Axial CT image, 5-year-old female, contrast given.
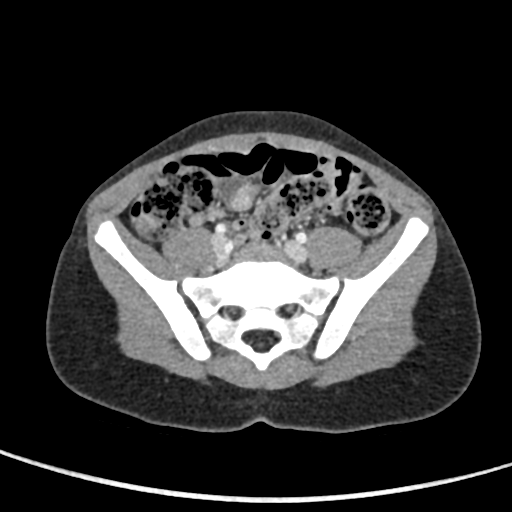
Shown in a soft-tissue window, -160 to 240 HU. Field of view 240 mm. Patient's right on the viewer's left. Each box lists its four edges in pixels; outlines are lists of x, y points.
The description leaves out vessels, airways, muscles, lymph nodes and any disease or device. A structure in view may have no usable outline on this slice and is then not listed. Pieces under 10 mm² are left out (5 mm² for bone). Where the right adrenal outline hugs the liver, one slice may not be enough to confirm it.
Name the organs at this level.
Small intestine and large intestine.
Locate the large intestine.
Outline (172, 160) (206, 172) (215, 183) (217, 194) (204, 214) (193, 214) (174, 236) (160, 242) (146, 241) (136, 233) (128, 214) (128, 207) (152, 182) (160, 168); outline (323, 154) (349, 158) (377, 183) (391, 207) (387, 227) (373, 236) (355, 231) (346, 222) (344, 202) (333, 199) (295, 219) (269, 241) (239, 245) (233, 236) (233, 222) (249, 217) (287, 179) (313, 172); about 26.4 cm² on this slice.
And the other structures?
Small intestine: outline (261, 141) (311, 151) (317, 155) (317, 163) (307, 173) (290, 175) (272, 188) (262, 187) (253, 204) (245, 211) (231, 209) (223, 202) (218, 184) (207, 170) (179, 161) (180, 157) (193, 152) (246, 150); left=320, top=200, right=342, bottom=215; about 11.3 cm² on this slice
Skeleton: outline (106, 221) (112, 223) (130, 253) (148, 271) (160, 279) (176, 282) (176, 291) (193, 316) (209, 351) (207, 358) (196, 359) (184, 348) (162, 311) (148, 293) (95, 240) (100, 225); outline (244, 261) (277, 261) (309, 278) (324, 280) (336, 277) (338, 280) (337, 291) (319, 315) (307, 311) (298, 302) (283, 303) (275, 308) (275, 314) (287, 322) (305, 313) (315, 318) (317, 324) (305, 343) (284, 351) (264, 369) (259, 369) (237, 350) (215, 340) (206, 326) (215, 315) (203, 317) (182, 287) (187, 277) (206, 278) with a hole (224, 304) (240, 305) (246, 310) (245, 315) (238, 321) (221, 318) (215, 312) with a hole (254, 327) (275, 329) (282, 339) (267, 353) (256, 353) (240, 339) (244, 330); outline (413, 217) (420, 219) (427, 226) (427, 233) (364, 304) (339, 346) (328, 356) (317, 357) (315, 353) (318, 341) (344, 288) (344, 279) (361, 278) (378, 266) (394, 248) (408, 221)
Outer skin contour: outline (242, 110) (294, 111) (325, 120) (393, 163) (433, 200) (469, 272) (481, 330) (479, 359) (473, 377) (449, 406) (418, 421) (349, 433) (322, 434) (265, 425) (210, 433) (154, 425) (123, 415) (78, 395) (59, 378) (46, 345) (47, 306) (58, 258) (86, 199) (112, 174) (176, 131) (209, 116)